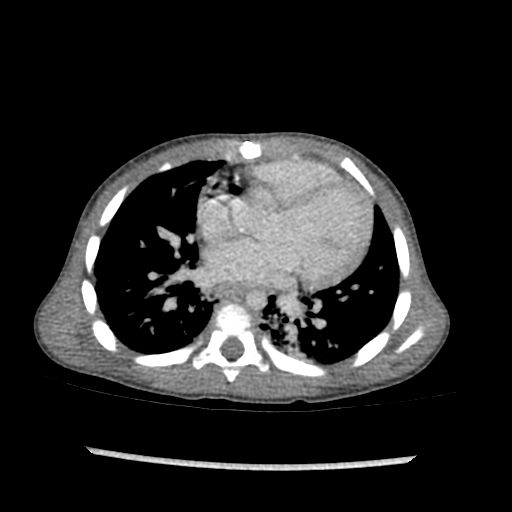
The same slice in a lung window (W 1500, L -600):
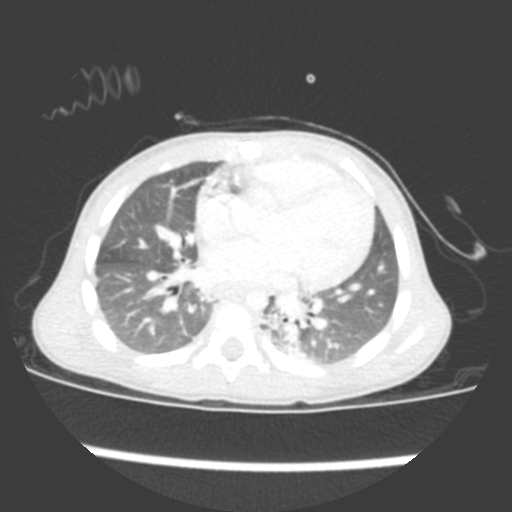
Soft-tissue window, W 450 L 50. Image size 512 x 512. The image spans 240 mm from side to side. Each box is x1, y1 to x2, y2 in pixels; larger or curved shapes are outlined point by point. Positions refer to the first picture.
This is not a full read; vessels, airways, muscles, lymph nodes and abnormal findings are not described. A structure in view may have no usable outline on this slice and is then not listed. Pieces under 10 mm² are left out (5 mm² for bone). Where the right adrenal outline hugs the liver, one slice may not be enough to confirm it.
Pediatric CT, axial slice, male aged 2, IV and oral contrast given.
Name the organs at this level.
Right lung, heart, esophagus, vertebral canal and left lung.
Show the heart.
Outline [284, 158, 328, 164, 363, 192, 371, 210, 371, 226, 369, 241, 359, 264, 339, 281, 312, 291, 251, 287, 232, 278, 208, 281, 199, 237, 199, 221, 204, 207, 241, 171, 259, 162].
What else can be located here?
- Right lung: outline [191, 162, 219, 164, 202, 179, 191, 231, 182, 236, 158, 223, 155, 226, 157, 236, 172, 249, 177, 263, 170, 273, 151, 269, 145, 274, 154, 284, 143, 298, 150, 300, 160, 296, 163, 300, 159, 310, 163, 314, 175, 312, 178, 296, 172, 293, 171, 288, 178, 287, 180, 291, 188, 283, 196, 290, 199, 309, 207, 314, 207, 320, 190, 341, 168, 351, 134, 349, 117, 335, 100, 305, 96, 291, 99, 280, 95, 273, 96, 258, 112, 220, 125, 200, 148, 178] with a hole [146, 316, 154, 320, 153, 335, 146, 325, 137, 328]; x1=181 y1=243 x2=197 y2=261
- Esophagus: x1=218 y1=280 x2=243 y2=299
- Vertebral canal: x1=221 y1=336 x2=243 y2=358
- Left lung: outline [378, 211, 391, 235, 397, 261, 395, 301, 386, 323, 359, 346, 345, 351, 339, 342, 326, 334, 330, 321, 322, 315, 326, 306, 322, 293, 329, 291, 328, 297, 335, 297, 342, 304, 351, 298, 352, 292, 362, 286, 357, 281, 346, 288, 341, 285, 364, 263, 372, 245]
- Bone: x1=81 y1=281 x2=95 y2=312; x1=85 y1=237 x2=99 y2=269; x1=93 y1=321 x2=114 y2=350; x1=100 y1=189 x2=125 y2=224; x1=137 y1=350 x2=191 y2=366; x1=162 y1=163 x2=170 y2=169; outline [230, 305, 235, 308, 240, 308, 241, 312, 247, 316, 249, 325, 244, 329, 251, 332, 256, 351, 261, 357, 259, 362, 262, 365, 267, 365, 266, 371, 261, 371, 256, 364, 252, 363, 242, 366, 234, 365, 244, 352, 244, 346, 236, 335, 229, 335, 219, 347, 219, 351, 228, 365, 221, 366, 213, 362, 207, 362, 199, 368, 193, 365, 193, 360, 208, 346, 212, 333, 220, 329, 217, 324, 218, 314, 225, 307]; x1=223 y1=369 x2=238 y2=381; x1=239 y1=141 x2=260 y2=157; outline [263, 339, 267, 340, 267, 343, 276, 351, 303, 361, 307, 364, 315, 366, 320, 370, 321, 374, 314, 376, 294, 374, 279, 368, 273, 362, 268, 352, 263, 347]; outline [345, 158, 348, 158, 360, 171, 369, 184, 371, 191, 369, 191, 345, 168, 342, 167, 341, 163]; outline [383, 333, 387, 335, 387, 340, 384, 346, 372, 358, 362, 364, 356, 365, 355, 363, 358, 359, 360, 350, 371, 340]; x1=394 y1=229 x2=409 y2=275; x1=394 y1=293 x2=410 y2=328; x1=399 y1=330 x2=421 y2=351
- Body surface (skin): outline [279, 131, 315, 134, 342, 142, 371, 160, 398, 190, 411, 216, 427, 273, 448, 318, 445, 340, 423, 369, 390, 387, 347, 399, 256, 405, 147, 393, 70, 370, 45, 353, 35, 334, 37, 310, 64, 263, 86, 204, 106, 178, 139, 154, 175, 138, 203, 133]